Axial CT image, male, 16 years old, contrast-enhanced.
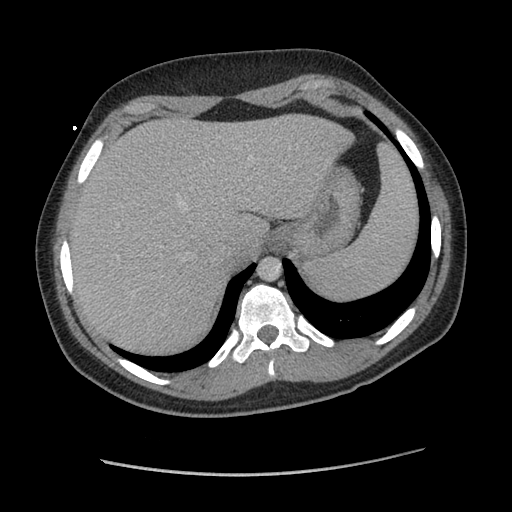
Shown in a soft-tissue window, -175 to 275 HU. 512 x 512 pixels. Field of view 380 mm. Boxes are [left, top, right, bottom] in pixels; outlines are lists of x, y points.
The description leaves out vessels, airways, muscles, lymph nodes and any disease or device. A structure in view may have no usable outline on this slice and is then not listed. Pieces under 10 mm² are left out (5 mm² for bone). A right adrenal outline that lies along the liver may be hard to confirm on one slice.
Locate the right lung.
Outline 250,266 253,267 253,270 241,286 237,296 235,312 225,338 219,348 206,361 180,371 157,371 123,355 122,353 124,352 150,358 175,356 197,346 213,328 222,307 228,284.
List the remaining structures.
Spinal canal: [258, 326, 277, 342]
Left lung: outline 410,164 421,179 429,207 429,267 423,285 409,304 380,329 359,337 328,335 313,324 294,302 286,284 283,262 288,260 293,265 301,281 315,295 336,304 362,300 391,286 408,267 420,233 420,205
Esophagus: [267, 222, 288, 254]
Liver: outline 290,114 322,118 353,134 353,139 327,171 307,214 270,222 257,256 228,275 210,328 191,347 172,353 148,354 126,349 106,338 89,319 78,298 72,234 84,188 108,148 123,134 159,118 243,123
Spleen: outline 381,143 398,154 413,185 417,207 414,244 402,270 385,286 355,299 333,299 310,283 303,265 341,252 365,228 382,192 378,157
Stomach: outline 335,166 347,168 358,182 359,207 355,226 348,241 340,249 314,258 300,257 290,248 290,230 294,224 304,221 310,214 326,178
Bones: [60, 242, 72, 291]; outline 97,140 102,143 99,155 86,178 81,182 78,180 80,166 90,148; outline 120,360 126,360 131,362 157,378 161,380 167,380 168,382 164,384 156,384 138,377 127,370 120,363; outline 234,330 238,334 235,344 229,350 227,355 217,365 211,367 209,365 210,361 232,335; outline 260,285 274,288 281,293 293,314 293,329 309,342 304,351 295,351 284,343 267,350 254,349 244,360 239,362 234,359 233,354 244,337 239,325 242,301 252,288 with a hole 265,324 274,325 279,330 276,339 269,347 256,335 256,332; [268, 362, 273, 374]; outline 300,316 316,330 329,338 333,343 330,346 325,346 313,340 301,331 298,327 298,319; outline 409,309 413,309 414,314 408,324 399,333 388,341 379,344 377,343 377,341 383,337 395,322; outline 399,130 403,132 417,148 421,156 421,166 417,165 411,159 400,143 396,134; [431, 217, 440, 256]
Skin surface: outline 284,48 326,50 354,61 423,125 443,152 459,186 467,232 465,273 455,317 442,337 398,367 370,383 323,401 231,417 170,415 129,403 93,383 73,367 58,344 48,319 36,271 36,235 52,184 93,106 123,78 177,58